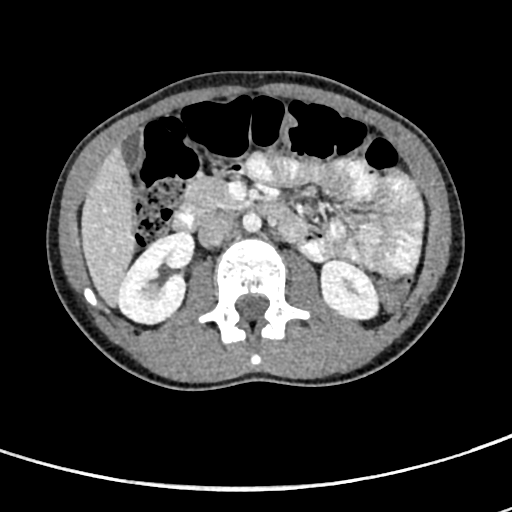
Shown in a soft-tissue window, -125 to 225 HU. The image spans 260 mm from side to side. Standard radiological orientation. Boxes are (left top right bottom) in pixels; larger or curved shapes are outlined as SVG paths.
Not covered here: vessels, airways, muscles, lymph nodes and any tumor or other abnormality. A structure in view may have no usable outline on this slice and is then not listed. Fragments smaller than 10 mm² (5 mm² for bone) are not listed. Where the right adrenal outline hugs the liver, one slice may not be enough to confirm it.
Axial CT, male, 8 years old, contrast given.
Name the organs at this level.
Liver, right kidney, gallbladder, large intestine, duodenum, small intestine, pancreas, spinal canal and left kidney.
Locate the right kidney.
Outline M177 232H186L193 240L192 255L183 270V300L170 316L158 323L137 322L120 309L118 296L123 281L136 260L148 248Z.
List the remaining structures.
- Liver: outline M116 145L130 187L133 250L117 291L116 302L112 306L101 296L90 274L83 249L82 216L90 187Z
- Gallbladder: outline M136 128H140L142 132L141 153L139 164L136 170L130 172L126 167L122 157L121 140L128 132Z
- Large intestine: outline M243 94L310 100L333 107L386 137L397 150L398 161L388 169L379 170L351 154L321 160L296 155L282 148L263 149L255 145L242 155L231 158L209 153L203 146L196 145L201 166L186 182L183 198L173 212L168 232L137 250L130 177L141 164L144 124L154 118L168 116L193 102L226 100Z; outline M403 277H409L412 280L409 293L404 303L397 311L388 312L383 308L376 289L383 282L392 281Z
- Duodenum: outline M185 202H191L212 211L214 214V218L211 221L200 225L193 232L173 229L171 226L172 218L178 208Z; outline M259 202L283 203L288 208V214L284 219L280 220L273 216L262 215L255 207V205Z
- Small intestine: outline M201 171L204 174L203 176L198 178L191 185L187 193V196L185 197L188 188V182L192 180Z; outline M255 150H283L321 162L355 157L377 172L396 167L406 170L419 188L424 208L422 242L413 274L386 278L341 257H331L320 263L309 260L280 235L278 224L293 212L308 224L321 228L336 217L342 203L327 196L315 182L292 188L279 187L262 183L244 173L223 172L225 166L245 160Z
- Pancreas: outline M205 177L217 178L226 183V191L233 201V208L220 207L210 209L196 203L189 198V194L193 185L198 180Z
- Spinal canal: outline M249 297L260 298L266 303V308L263 313L259 317L254 319H247L240 312L241 303L246 298Z
- Left kidney: outline M332 259L342 260L354 265L368 278L377 295L378 311L375 316L367 320L352 319L342 315L327 304L321 290V272L324 264Z
- Skeleton: (84 289 96 304); outline M244 240H259L275 250L285 270V301L309 314L306 319H289L284 325V335L279 339L261 334L269 323L264 316L270 301L265 294L258 292L249 290L234 302L239 316L234 325L244 332L242 340L226 343L214 320H199L218 304L217 270L222 256L232 245Z
- Outer skin contour: outline M231 70L299 71L345 84L416 125L433 143L449 171L459 198L464 227L459 277L444 307L418 340L395 360L369 375L328 386L252 382L198 391L163 387L131 374L105 356L76 325L56 293L46 252L47 219L57 180L75 147L107 118L169 84L199 74Z